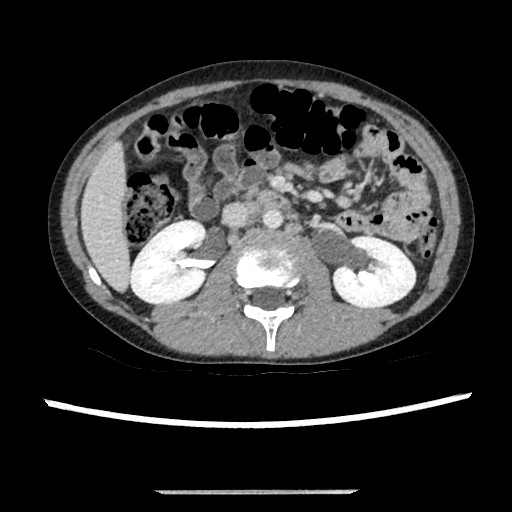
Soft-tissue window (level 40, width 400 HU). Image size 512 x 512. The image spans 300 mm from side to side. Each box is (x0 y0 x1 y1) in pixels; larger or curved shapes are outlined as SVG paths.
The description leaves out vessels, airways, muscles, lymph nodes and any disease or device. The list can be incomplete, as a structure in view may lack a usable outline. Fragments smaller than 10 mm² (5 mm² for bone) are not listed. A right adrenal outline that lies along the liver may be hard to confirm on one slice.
CT, axial slice, male, 9 years old, with intravenous contrast.
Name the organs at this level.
Liver, large intestine, right kidney, small intestine, spinal canal, duodenum and left kidney.
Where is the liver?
Outline M118 139L123 149L125 171L120 203L122 236L129 257L127 286L122 293L113 289L94 265L80 227V202L88 178L103 152Z; about 17.7 cm² on this slice.
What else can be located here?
- Large intestine: outline M138 170L152 174H166L169 177L170 185L180 193L181 198L171 219L161 225L141 246L133 248L124 237L122 200L128 176Z; outline M260 82L306 88L332 106L344 102L360 105L367 117L358 129L355 146L336 155L315 156L278 146L269 125L271 117L254 113L247 104L250 90Z; (417 216 439 259); about 33.9 cm² on this slice
- Right kidney: outline M181 220L199 222L205 229V238L200 246L188 250L177 264L180 268H202L204 280L186 297L168 303H148L132 290V265L138 253L156 233Z; about 15.6 cm² on this slice
- Small intestine: outline M208 100L233 106L241 131L252 122L263 125L281 158L275 167L265 172L261 184L222 200L217 214L203 221L188 213L187 182L181 175L184 155L177 149L162 147L153 159L145 162L135 154L133 143L148 115L159 112L168 118L182 105Z; outline M368 123L396 130L406 143L405 151L415 155L427 169L433 213L419 225L417 235L411 241H396L367 230L346 231L335 220L347 208L362 215L376 212L387 194L406 189L379 156L351 161L347 165L351 171L346 177L323 183L304 179L283 165L287 160L323 162L350 152L358 145L362 128Z; about 58.1 cm² on this slice
- Spinal canal: (253 285 284 309)
- Duodenum: (256 189 291 208); about 1.7 cm² on this slice
- Left kidney: outline M357 236L380 238L395 245L406 255L416 273L415 283L408 293L387 305L370 308L353 305L339 295L333 284V273L339 266L348 265L356 272L361 270L371 272L374 265L364 249L351 244L352 238Z; about 13.6 cm² on this slice
- Skeleton: (90 269 99 282); outline M253 251H256L260 254L258 258V264L262 268L272 270L281 267L286 271L288 278L290 280L295 279L297 281L296 283L291 286L285 283L280 285H261L255 287L242 286L237 280V265L246 252Z; outline M247 305L254 306L266 311H273L278 308L287 307H291L293 309V312L278 324L275 331V341L273 349L269 350L266 346L267 333L263 325L256 319L246 315L244 312V308Z
- Outer skin contour: outline M235 60H293L357 76L415 108L455 154L473 204L475 226L471 258L463 281L448 304L413 334L382 349L324 365L184 363L158 357L126 342L89 314L64 285L50 250L48 203L56 173L73 144L100 117L146 88L194 68Z